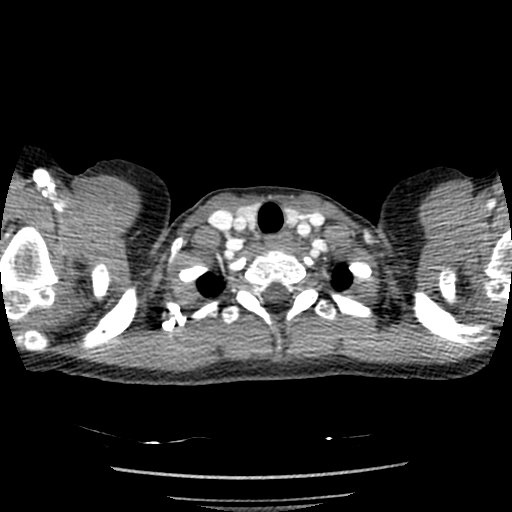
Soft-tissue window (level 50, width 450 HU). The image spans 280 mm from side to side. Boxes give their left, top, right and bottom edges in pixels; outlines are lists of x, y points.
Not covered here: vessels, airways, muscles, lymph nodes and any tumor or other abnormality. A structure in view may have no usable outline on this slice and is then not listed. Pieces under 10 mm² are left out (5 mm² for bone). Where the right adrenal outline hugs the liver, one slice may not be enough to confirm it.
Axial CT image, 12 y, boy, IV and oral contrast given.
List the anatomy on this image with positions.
| Organ or tissue | Where |
|---|---|
| Spinal canal | outline (273, 284) (279, 284) (286, 288) (288, 297) (285, 302) (280, 304) (272, 304) (265, 299) (263, 293) (264, 289) (267, 286) |
| Right lung | outline (207, 273) (210, 273) (220, 278) (222, 282) (221, 289) (217, 293) (212, 295) (203, 294) (198, 287) (198, 280) |
| Left lung | left=333, top=266, right=351, bottom=288 |
| Esophagus | left=265, top=233, right=293, bottom=245 |
| Bones | outline (24, 227) (34, 228) (41, 236) (57, 281) (51, 285) (54, 299) (49, 306) (36, 305) (18, 319) (12, 319) (7, 313) (4, 302) (1, 257) (13, 237); outline (28, 330) (37, 332) (46, 341) (45, 345) (41, 349) (28, 348) (23, 343) (18, 341) (17, 337); outline (128, 289) (133, 289) (136, 300) (135, 311) (129, 324) (108, 342) (104, 342) (92, 347) (85, 347) (85, 337) (98, 325) (101, 319) (115, 307); outline (99, 264) (103, 264) (105, 266) (109, 277) (105, 293) (101, 296) (97, 296) (94, 293) (92, 279) (92, 272); left=179, top=265, right=207, bottom=282; left=193, top=302, right=217, bottom=318; left=222, top=306, right=238, bottom=324; left=230, top=257, right=245, bottom=270; outline (240, 290) (248, 291) (255, 297) (259, 302) (259, 305) (268, 314) (271, 323) (268, 323) (260, 315) (246, 308) (238, 301) (236, 297); outline (271, 251) (280, 251) (294, 257) (303, 266) (305, 275) (299, 281) (289, 284) (292, 288) (291, 290) (280, 280) (274, 279) (260, 291) (258, 295) (254, 293) (252, 288) (253, 285) (244, 276) (246, 271) (258, 256) (263, 256); outline (306, 289) (313, 289) (316, 292) (317, 296) (315, 300) (307, 308) (303, 309) (290, 319) (288, 319) (287, 314) (292, 308) (296, 296); left=304, top=256, right=312, bottom=265; left=315, top=300, right=335, bottom=319; outline (334, 294) (348, 297) (360, 303) (368, 308) (369, 314) (365, 317) (361, 317) (354, 316) (348, 313) (343, 313) (333, 298); left=349, top=262, right=371, bottom=278; outline (418, 292) (422, 292) (441, 309) (447, 312) (457, 324) (465, 326) (483, 326) (489, 331) (488, 340) (476, 347) (439, 338) (440, 337) (427, 328) (416, 315) (414, 308) (416, 304) (415, 294); outline (446, 270) (453, 273) (455, 278) (453, 282) (455, 291) (452, 301) (449, 301) (442, 294) (439, 285) (440, 274); outline (508, 230) (508, 238) (510, 240) (511, 246) (511, 266) (509, 272) (509, 285) (507, 296) (506, 300) (505, 298) (492, 299) (488, 296) (485, 287) (491, 279) (485, 270) (491, 261) (494, 248) (498, 241) (502, 237) (502, 235) |
| Skin surface | outline (31, 148) (47, 152) (71, 171) (113, 159) (143, 166) (162, 180) (173, 204) (180, 209) (216, 190) (264, 186) (316, 192) (359, 214) (372, 216) (396, 184) (424, 170) (447, 167) (473, 176) (493, 177) (499, 183) (510, 210) (511, 229) (510, 302) (493, 350) (476, 372) (441, 380) (336, 375) (205, 385) (146, 385) (32, 369) (16, 345) (1, 302) (0, 283) (1, 210) (18, 162) |